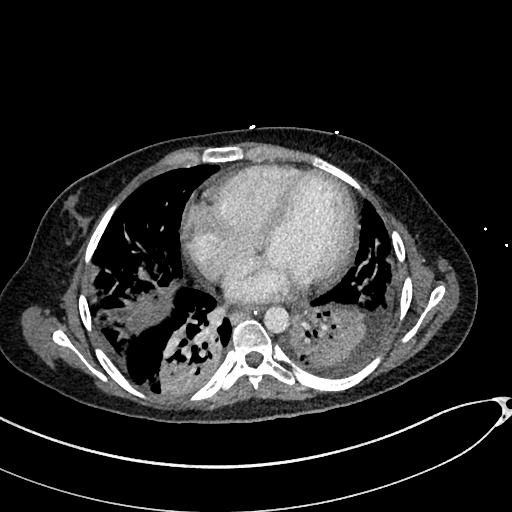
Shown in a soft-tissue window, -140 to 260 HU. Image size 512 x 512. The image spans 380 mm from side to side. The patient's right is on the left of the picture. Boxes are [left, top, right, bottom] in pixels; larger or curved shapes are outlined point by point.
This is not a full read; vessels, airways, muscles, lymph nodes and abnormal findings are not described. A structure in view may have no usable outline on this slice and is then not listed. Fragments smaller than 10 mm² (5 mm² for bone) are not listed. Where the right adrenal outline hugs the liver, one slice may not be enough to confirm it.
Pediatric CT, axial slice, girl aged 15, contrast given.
Structures:
Spinal canal at [245, 351, 262, 367]. Right lung: outline 203,165 217,169 191,192 183,207 177,231 181,275 166,285 160,285 142,262 133,274 132,284 137,289 133,291 129,287 125,291 126,297 119,298 119,306 102,307 95,285 99,269 92,258 114,213 148,180 170,170; [106, 332, 114, 340]; outline 182,288 191,288 208,294 213,298 215,304 205,314 204,321 200,322 195,318 192,311 188,313 184,322 172,331 165,343 161,351 159,366 153,375 153,381 147,379 138,383 131,376 128,369 128,348 131,342 143,332 159,325 172,315 176,296; [152, 384, 158, 390]; [218, 320, 231, 343]; 65.8 cm². Left lung: outline 365,201 373,207 381,219 389,241 389,250 383,258 384,269 388,273 383,292 383,301 371,308 366,305 367,302 372,301 371,294 367,293 365,288 370,285 378,271 378,264 376,263 372,273 360,283 355,280 350,282 358,292 356,301 348,303 329,299 324,302 318,302 317,300 338,285 351,269 355,270 354,276 356,277 362,268 370,262 372,257 378,255 381,241 376,236 373,238 373,244 367,248 366,257 359,262 356,257 360,248 362,208; 14.8 cm². Heart at outline 260,160 297,162 319,168 344,181 355,196 359,209 355,256 341,278 315,297 289,302 224,299 206,290 184,260 180,228 192,192 208,177 226,167; 117.9 cm². Esophagus: [242, 304, 266, 319]; 1.7 cm². Right breast at outline 78,188 81,188 81,192 76,206 78,213 82,217 92,215 94,218 88,231 83,238 68,246 66,245 64,239 69,233 71,225 62,211 62,204 66,196; 5.3 cm². Left breast at outline 355,153 366,156 379,164 391,177 392,182 386,185 377,185 370,181 354,162 352,155; 3.9 cm². Bones: outline 56,330 61,330 65,334 71,344 87,363 105,376 105,381 92,372 75,351 67,346 60,345 53,340 52,336; [79, 296, 91, 329]; outline 114,206 115,207 93,252 89,259 86,261 86,249 92,235 107,211; outline 96,350 100,350 103,352 131,387 142,394 143,396 141,397 129,392 114,380 100,363 96,355; outline 246,320 253,320 262,327 271,344 271,358 289,374 293,375 294,382 289,384 265,373 261,375 261,379 257,383 258,386 255,388 249,380 250,376 245,373 239,376 228,388 220,387 209,397 192,399 193,395 211,379 223,363 228,352 235,350 234,330 with a hole 252,350 260,352 264,357 256,368 249,367 245,362 244,356; [203, 147, 242, 161]; [274, 345, 290, 362]; outline 377,358 379,359 378,363 367,375 357,383 342,390 320,390 303,385 296,377 295,372 297,370 292,365 293,364 301,370 320,378 341,379 356,374; outline 316,159 321,160 342,171 353,179 359,187 355,187 336,175 321,168 320,166 322,163 320,161 317,162 315,165 314,162; [392, 232, 405, 260]; [400, 278, 412, 318]; outline 439,286 443,286 444,288 443,295 438,302 426,312 415,333 406,341 403,341 405,335 415,326 427,307 431,293. Skin surface at outline 272,126 334,132 366,144 393,162 409,178 455,235 475,273 477,303 471,326 451,356 407,383 370,399 329,411 252,423 165,423 128,417 76,401 25,374 1,355 1,288 26,258 44,214 65,189 87,174 152,144 188,136.